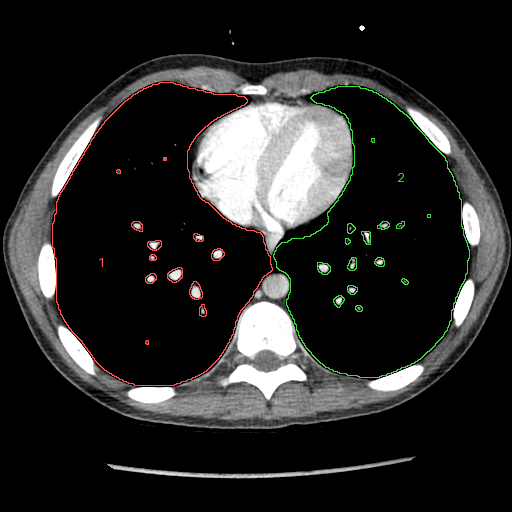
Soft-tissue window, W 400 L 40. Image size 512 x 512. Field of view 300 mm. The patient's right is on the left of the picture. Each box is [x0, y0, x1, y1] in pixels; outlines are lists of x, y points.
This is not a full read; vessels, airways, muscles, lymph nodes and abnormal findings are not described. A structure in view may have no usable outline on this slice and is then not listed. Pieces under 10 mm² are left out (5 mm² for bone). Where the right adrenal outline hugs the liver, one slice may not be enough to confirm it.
Transverse CT slice, 14 y, boy.
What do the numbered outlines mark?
1: right lung
2: left lung
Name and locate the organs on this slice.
Right lung: outline 159,82 173,82 214,94 236,94 247,99 244,105 218,117 195,137 187,151 187,168 203,200 233,224 262,234 272,270 262,278 240,311 229,342 206,371 174,385 134,385 104,370 60,314 56,302 52,223 60,192 104,121 133,94 with a hole 134,221 142,225 141,231 131,225 with a hole 156,240 161,245 153,250 147,243 with a hole 218,248 224,254 214,260 211,254 with a hole 178,267 182,269 182,276 173,282 167,274 with a hole 151,273 156,278 148,283 145,278 with a hole 194,281 202,292 197,299 189,293; area 150.9 cm²
Heart: outline 261,101 315,104 329,108 344,119 351,139 351,168 337,197 318,216 286,230 249,227 232,221 200,194 193,178 194,155 203,132 224,116; area 56.6 cm²
Vertebral canal: [253, 350, 281, 372]
Esophagus: [267, 231, 277, 244]
Left lung: outline 337,86 359,86 386,98 406,114 445,157 461,199 461,225 469,249 467,273 443,336 414,363 379,377 359,377 333,371 311,354 299,337 286,305 290,279 276,267 273,257 281,242 309,236 327,223 327,212 350,179 354,146 348,119 333,107 310,98 with a hole 362,231 370,233 369,244 363,239 with a hole 352,257 356,259 356,267 350,270 347,266 with a hole 318,262 326,263 330,270 323,274 317,268 with a hole 339,295 344,299 338,307 333,300; area 122.0 cm²
Bone: [38, 245, 55, 296]; outline 96,121 97,124 81,154 61,188 54,194 52,192 53,181 60,164 78,139; outline 61,327 69,331 87,352 92,361 93,373 87,372 68,353 59,336 59,329; [129, 387, 173, 403]; outline 288,364 295,365 304,374 304,379 290,379 279,384 269,398 267,398 256,385 243,380 234,382 231,381 229,378 233,372 241,365 250,365 258,371 267,373 275,371 282,366 286,366; [238, 302, 295, 356]; [243, 86, 265, 93]; outline 411,366 420,366 422,370 414,380 406,385 394,390 379,390 373,388 370,385 372,382 376,380 394,374; outline 409,110 418,112 432,123 445,136 449,143 449,151 445,152 441,150 432,141 415,121 410,114; [454, 281, 473, 324]; [462, 204, 479, 244]
Body surface (skin): outline 173,54 207,54 244,62 315,56 364,62 410,85 458,128 489,174 510,221 511,259 510,271 478,335 462,357 438,380 401,405 361,417 278,429 203,429 140,421 117,413 74,386 47,359 26,323 1,261 1,230 34,168 70,120 128,70 148,60